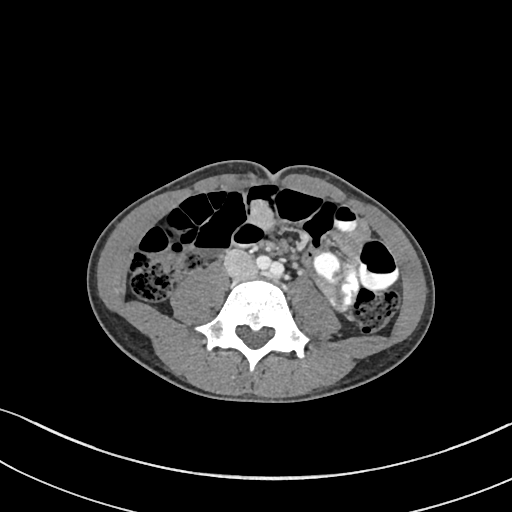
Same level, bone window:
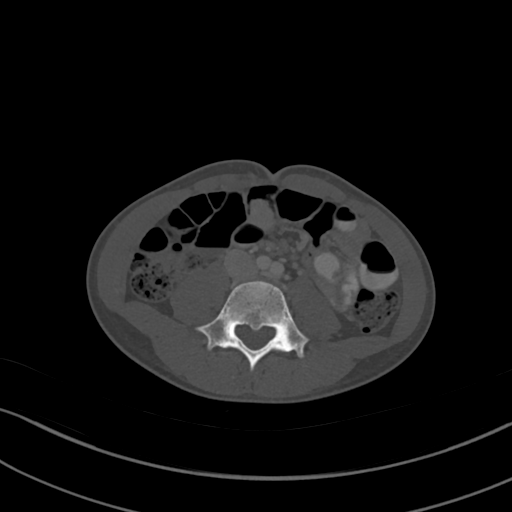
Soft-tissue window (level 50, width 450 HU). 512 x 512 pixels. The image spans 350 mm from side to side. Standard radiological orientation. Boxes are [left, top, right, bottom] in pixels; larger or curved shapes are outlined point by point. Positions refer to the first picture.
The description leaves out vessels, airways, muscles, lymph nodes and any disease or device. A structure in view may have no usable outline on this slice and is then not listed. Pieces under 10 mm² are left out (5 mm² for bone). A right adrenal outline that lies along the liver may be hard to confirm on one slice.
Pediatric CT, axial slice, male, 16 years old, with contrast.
On this slice:
The small intestine is at outline 270,183 334,200 354,210 393,255 399,271 395,283 379,291 360,286 352,298 347,316 344,316 307,273 296,244 298,235 293,231 275,233 251,247 233,247 221,259 207,261 195,251 194,241 200,228 222,206 230,190. Large intestine: outline 210,190 225,190 227,196 201,224 193,240 193,250 204,263 186,275 166,300 151,303 137,298 129,286 128,267 141,236 185,198; [350, 287, 401, 334]. The bones are at outline 256,280 279,288 296,327 308,340 304,344 302,357 293,349 288,352 273,349 263,355 251,370 248,359 237,348 215,345 208,349 207,337 196,328 211,322 219,314 237,285 with a hole 244,323 254,330 263,325 273,327 275,334 264,346 250,349 235,333 235,327. Skin surface at outline 228,160 245,160 269,170 299,165 326,170 376,200 410,232 429,265 435,301 423,337 400,363 362,385 316,399 290,403 229,401 198,395 166,381 129,357 107,335 94,314 86,284 90,255 104,229 125,208 146,194 198,168.